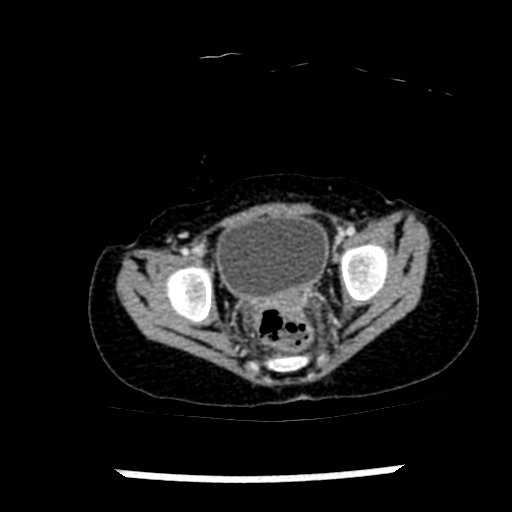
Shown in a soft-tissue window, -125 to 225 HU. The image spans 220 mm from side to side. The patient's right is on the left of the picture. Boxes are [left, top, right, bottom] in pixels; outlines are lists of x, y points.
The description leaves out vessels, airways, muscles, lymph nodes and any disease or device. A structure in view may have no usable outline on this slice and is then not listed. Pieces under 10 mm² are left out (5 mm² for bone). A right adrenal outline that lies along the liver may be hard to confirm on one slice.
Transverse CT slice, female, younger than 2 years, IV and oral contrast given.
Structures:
| Label | Position |
|---|---|
| Urinary bladder | outline 278,215 308,218 320,227 327,244 323,271 312,285 284,295 268,299 239,297 226,286 220,274 220,238 227,228 242,220 |
| Rectum | outline 265,302 297,305 309,318 315,330 315,339 311,346 304,351 288,354 270,349 251,338 243,327 244,313 251,306 |
| Uterus and cervix | [279, 289, 307, 305] |
| Bones | [168, 268, 210, 321]; [267, 356, 307, 371]; [342, 245, 386, 300] |
| Skin surface | outline 278,174 346,178 377,191 389,204 406,202 438,220 461,251 475,288 475,325 463,346 445,365 423,377 380,391 355,395 299,393 284,399 233,405 156,395 126,381 104,356 92,323 92,291 98,266 106,251 135,241 155,218 169,208 205,202 245,178 |